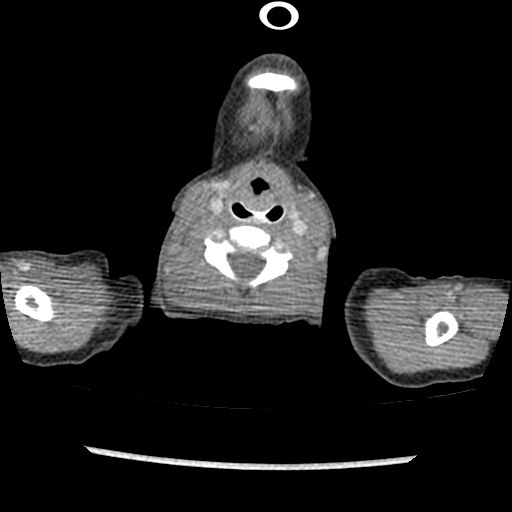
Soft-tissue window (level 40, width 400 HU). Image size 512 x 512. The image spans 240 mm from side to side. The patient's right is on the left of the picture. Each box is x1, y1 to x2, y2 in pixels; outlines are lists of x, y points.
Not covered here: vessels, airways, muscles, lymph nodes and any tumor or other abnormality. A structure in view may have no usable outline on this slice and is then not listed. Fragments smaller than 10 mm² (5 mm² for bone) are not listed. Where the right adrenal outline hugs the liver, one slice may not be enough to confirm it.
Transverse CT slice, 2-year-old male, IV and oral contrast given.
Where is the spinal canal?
At x1=231 y1=250 x2=264 y2=278.
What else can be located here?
Skeleton: x1=15 y1=285 x2=52 y2=321; outline [207, 237, 215, 243, 227, 242, 232, 247, 233, 249, 231, 251, 228, 251, 225, 255, 225, 259, 231, 271, 231, 276, 223, 274, 214, 265, 206, 260, 204, 253, 207, 246, 204, 242]; x1=230 y1=226 x2=269 y2=248; x1=250 y1=72 x2=294 y2=90; x1=251 y1=210 x2=270 y2=222; outline [271, 248, 277, 253, 291, 254, 292, 256, 287, 260, 288, 266, 282, 274, 259, 283, 255, 286, 252, 282, 258, 277, 267, 263, 267, 260, 263, 254]; x1=426 y1=311 x2=457 y2=346
Outer skin contour: outline [267, 54, 291, 59, 302, 70, 309, 85, 311, 135, 307, 170, 330, 210, 335, 230, 328, 265, 328, 300, 323, 314, 309, 323, 258, 325, 182, 319, 152, 312, 142, 317, 110, 347, 84, 361, 55, 366, 41, 366, 28, 361, 18, 348, 1, 303, 1, 252, 90, 250, 100, 254, 121, 274, 148, 277, 156, 266, 174, 201, 206, 161, 214, 120, 232, 80, 247, 63]; outline [377, 267, 430, 277, 489, 277, 510, 286, 510, 302, 497, 339, 486, 364, 476, 376, 458, 383, 407, 388, 387, 381, 360, 357, 346, 330, 342, 305, 353, 282, 362, 273]